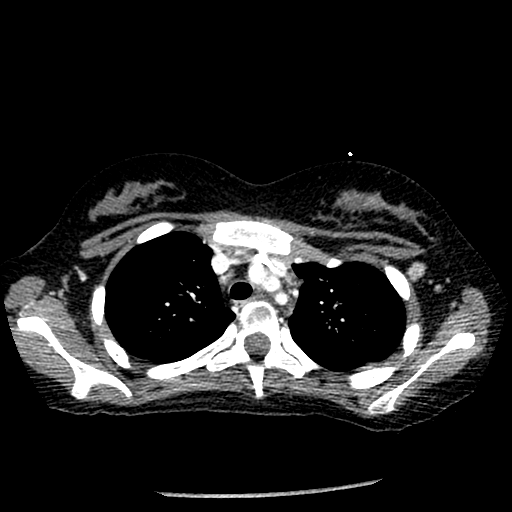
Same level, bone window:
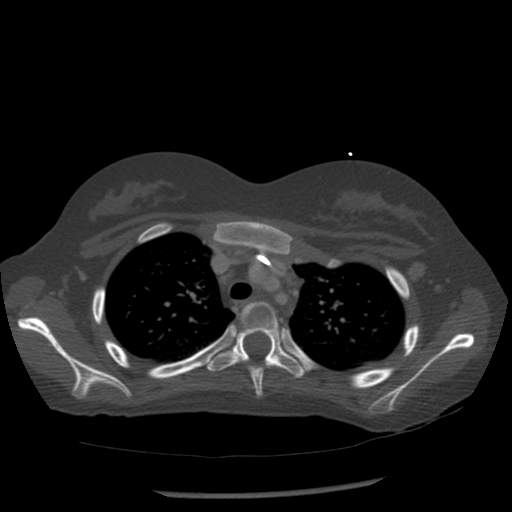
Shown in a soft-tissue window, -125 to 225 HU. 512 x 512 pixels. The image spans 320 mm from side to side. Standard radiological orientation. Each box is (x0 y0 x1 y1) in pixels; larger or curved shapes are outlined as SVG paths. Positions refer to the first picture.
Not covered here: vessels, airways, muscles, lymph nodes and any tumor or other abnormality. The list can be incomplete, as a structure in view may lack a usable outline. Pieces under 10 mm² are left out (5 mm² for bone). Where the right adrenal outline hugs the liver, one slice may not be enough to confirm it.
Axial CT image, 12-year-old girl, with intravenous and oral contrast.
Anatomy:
Spinal canal: outline M255 332L265 334L270 340L269 350L266 355L262 358H257L249 355L244 347V339L249 334Z. Right lung at outline M175 232L191 234L210 250L209 266L217 282L221 303L233 313V318L218 337L187 356L174 361H158L131 353L117 339L106 317V287L112 273L129 252Z with a hole M186 289L193 291L202 302H193Z. Left lung: outline M311 262L329 270L345 264H364L385 277L398 296L404 314L399 341L387 355L347 369H332L314 360L295 341L290 318L304 279L294 267Z with a hole M337 299L342 304L333 310L331 305Z. Esophagus: (234 299 251 307). Right breast at outline M153 179H165L175 182L184 187L189 196L175 203L137 213L100 217L97 223L87 219L86 209L88 205L114 184L121 181Z. Left breast at outline M353 185L382 188L386 192V200L388 202L404 204L428 214L435 225L437 233L436 241H431L426 238L409 221L395 213L382 210H371L360 213L337 212L332 205L335 196L345 187Z. The skeleton is at outline M31 316L43 318L60 345L72 357L114 376L125 385L131 394L128 396L113 385L98 382L90 386L85 396L77 397L74 395L72 389L75 383V374L68 361L51 345H49L48 340L41 334L30 330H21L18 327L17 321L20 318Z; outline M100 287L104 289V303L102 320L99 324H97L93 319L91 306L94 292Z; outline M107 339L115 342L124 351L127 356L129 367H123L119 365L108 353L104 345V341Z; outline M163 222L169 224L172 227L171 229L165 233L145 241L138 242L137 239L142 232L158 223Z; outline M260 301L266 302L274 310L278 328L280 330L284 327L289 331L291 339L316 367L305 371L300 377H295L280 367H267L264 359L271 342L264 333L256 331L244 338V349L249 357L247 361L214 371H210L204 364L171 378L158 379L148 374V371L156 366L192 356L220 338L231 324L239 332L243 329L239 315L243 307L250 302Z; outline M232 221H253L266 223L276 227L292 238L289 247L284 253H274L269 251L262 252L255 246L248 247L215 241L213 239V234L216 229V224Z; outline M249 366H261L263 368L261 388L262 394L259 396L256 394L255 388L253 386L254 383L250 375V371L248 368Z; (327 258 339 266); outline M383 367L394 368L391 374L383 381L368 388H356L352 386L350 378L351 376L369 369Z; outline M457 333L473 334V344L469 348H456L454 350H450L434 360L401 391L395 399L392 409L387 411L386 406L388 404V400L373 406L370 410L369 409L370 405L373 402L384 394L403 384L412 377L423 364L432 356L438 353Z; outline M386 267L394 268L402 274L407 281L410 292L407 299L400 295L391 283L385 271Z; outline M414 324H416L419 328L418 339L413 351L410 354L404 356V335L406 330Z. Outer skin contour: outline M157 152L196 156L256 183L270 182L315 165L341 160L380 164L418 183L443 207L484 260L505 297V310L495 344L474 387L433 419L389 432L371 431L319 415H251L213 411L80 415L53 407L32 379L16 345L1 298V263L43 238L73 195L95 174L120 160Z.